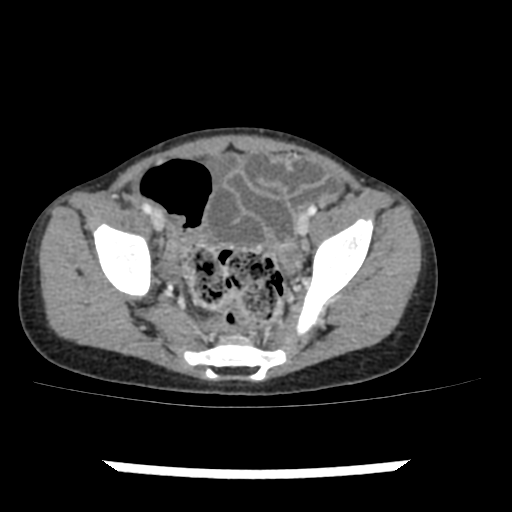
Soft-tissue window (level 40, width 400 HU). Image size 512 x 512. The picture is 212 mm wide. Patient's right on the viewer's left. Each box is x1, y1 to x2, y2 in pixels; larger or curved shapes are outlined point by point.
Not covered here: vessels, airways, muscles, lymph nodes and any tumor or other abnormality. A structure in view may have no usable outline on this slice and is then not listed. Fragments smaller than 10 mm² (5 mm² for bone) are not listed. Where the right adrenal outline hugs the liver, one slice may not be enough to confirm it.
Transverse CT slice, 3 y, female, contrast-enhanced.
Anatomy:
[{"structure": "small bowel", "location": ["outline [251, 151, 312, 156, 338, 173, 346, 184, 345, 192, 335, 202, 310, 203, 297, 217, 297, 242, 283, 245, 276, 252, 259, 245, 218, 243, 205, 231, 207, 209, 216, 191, 216, 175, 204, 158, 221, 152]"], "area": "area 17.5 cm²"},
{"structure": "large bowel", "location": ["outline [172, 157, 189, 157, 203, 162, 211, 169, 214, 180, 213, 193, 206, 205, 201, 229, 189, 241, 181, 244, 163, 210, 157, 204, 140, 198, 137, 191, 138, 178, 144, 169]"], "area": "area 7.5 cm²"},
{"structure": "rectum", "location": ["outline [192, 242, 202, 242, 211, 247, 269, 252, 277, 261, 286, 286, 277, 320, 245, 332, 224, 332, 206, 327, 206, 310, 191, 297, 181, 267, 181, 251]"], "area": "area 12.8 cm²"},
{"structure": "gonads", "location": ["x1=155 y1=258 x2=181 y2=281", "x1=279 y1=246 x2=302 y2=271"], "area": "area 1.7 cm²"},
{"structure": "bone", "location": ["outline [102, 224, 139, 236, 145, 241, 150, 258, 150, 283, 144, 294, 132, 295, 119, 290, 104, 273, 94, 240, 94, 232]", "outline [229, 344, 241, 346, 247, 345, 264, 352, 281, 350, 285, 354, 285, 360, 282, 363, 269, 367, 261, 379, 253, 379, 251, 376, 259, 370, 261, 367, 259, 365, 216, 366, 205, 363, 192, 365, 184, 357, 185, 352, 204, 352, 221, 345]", "x1=208 y1=371 x2=218 y2=378", "outline [359, 219, 370, 220, 372, 224, 369, 244, 361, 265, 348, 282, 324, 303, 315, 322, 300, 333, 297, 327, 299, 316, 311, 282, 314, 257, 318, 248, 324, 241, 353, 225]"]},
{"structure": "body surface (skin)", "location": ["outline [221, 127, 266, 128, 313, 142, 394, 188, 420, 214, 436, 256, 436, 295, 419, 344, 399, 367, 375, 379, 333, 389, 273, 397, 222, 397, 150, 390, 85, 377, 51, 362, 32, 344, 20, 318, 18, 286, 26, 241, 41, 213, 68, 190, 157, 145, 191, 132]"]}]